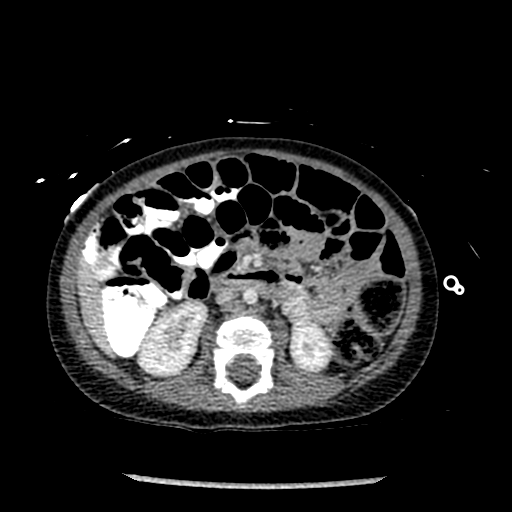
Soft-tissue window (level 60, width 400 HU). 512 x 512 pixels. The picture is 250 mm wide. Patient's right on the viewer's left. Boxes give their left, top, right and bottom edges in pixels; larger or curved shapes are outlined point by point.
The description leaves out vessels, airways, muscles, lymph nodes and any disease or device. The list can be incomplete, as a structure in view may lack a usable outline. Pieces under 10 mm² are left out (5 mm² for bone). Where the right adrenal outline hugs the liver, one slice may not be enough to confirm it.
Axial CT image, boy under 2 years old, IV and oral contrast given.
Outlined structures:
Liver: outline (81, 257) (85, 262) (97, 289) (101, 324) (112, 354) (110, 356) (104, 353) (94, 342) (86, 328) (81, 314) (77, 285) (78, 260). Large intestine at outline (98, 221) (99, 229) (96, 241) (95, 255) (93, 261) (90, 264) (85, 259) (81, 248) (89, 229) (94, 223); outline (117, 275) (147, 277) (168, 298) (167, 304) (152, 321) (131, 358) (120, 357) (112, 350) (102, 319) (99, 284); outline (377, 277) (398, 278) (406, 285) (406, 301) (399, 323) (391, 334) (382, 339) (383, 350) (375, 359) (355, 368) (338, 365) (333, 361) (332, 332) (345, 316) (346, 308) (353, 301) (358, 287) (364, 281). The small intestine is at outline (251, 150) (316, 166) (369, 194) (393, 227) (407, 266) (407, 278) (380, 274) (363, 279) (329, 333) (307, 321) (290, 322) (286, 319) (277, 302) (284, 288) (282, 272) (265, 265) (264, 257) (257, 251) (245, 253) (234, 267) (214, 274) (209, 280) (210, 294) (205, 300) (171, 299) (147, 275) (116, 273) (96, 283) (91, 267) (97, 253) (101, 219) (118, 196) (192, 162). The right kidney is at outline (185, 301) (201, 302) (205, 304) (208, 311) (191, 360) (182, 371) (174, 375) (157, 376) (146, 373) (138, 365) (138, 352) (142, 343) (153, 324) (164, 312). Duodenum at left=211, top=267, right=282, bottom=299. Spinal canal at left=225, top=354, right=261, bottom=384. Left kidney: left=289, top=322, right=331, bottom=371. The bones are at outline (241, 316) (250, 316) (259, 320) (270, 333) (271, 342) (267, 347) (273, 351) (269, 372) (272, 386) (266, 392) (256, 393) (244, 402) (238, 403) (230, 393) (223, 392) (220, 387) (214, 385) (216, 380) (214, 350) (220, 347) (216, 339) (217, 331) (221, 325) with a hole (237, 353) (250, 353) (262, 366) (261, 377) (258, 382) (244, 391) (239, 390) (224, 377) (225, 365). Skin surface at outline (215, 136) (284, 137) (319, 144) (369, 169) (415, 214) (429, 244) (440, 281) (437, 323) (433, 342) (420, 370) (408, 386) (381, 409) (350, 420) (270, 431) (182, 429) (133, 421) (104, 409) (89, 399) (62, 367) (48, 329) (46, 291) (52, 254) (68, 212) (88, 189) (126, 164) (168, 146).